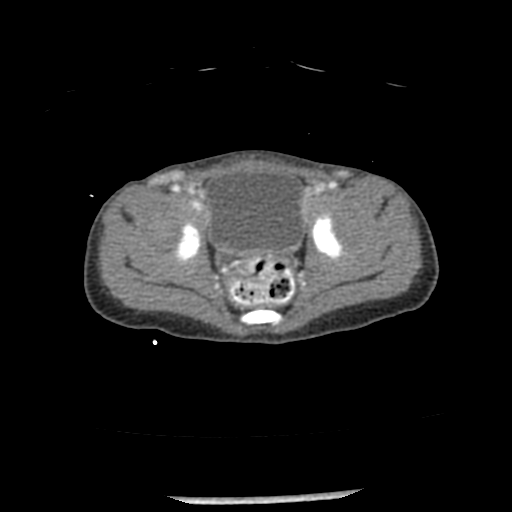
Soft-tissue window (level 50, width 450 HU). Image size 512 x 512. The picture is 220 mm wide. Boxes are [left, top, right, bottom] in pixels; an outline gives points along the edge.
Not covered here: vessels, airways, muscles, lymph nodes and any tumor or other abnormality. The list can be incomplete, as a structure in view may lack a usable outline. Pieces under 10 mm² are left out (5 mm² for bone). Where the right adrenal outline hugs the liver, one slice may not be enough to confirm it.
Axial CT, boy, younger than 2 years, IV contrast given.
Outlined structures:
| Structure | Location |
|---|---|
| Urinary bladder | outline 244,169 287,172 300,181 303,190 303,239 294,251 287,254 236,253 221,251 211,244 204,189 213,177 |
| Rectum | outline 240,255 270,255 291,262 295,270 295,292 292,299 286,305 279,307 239,308 233,306 224,291 221,269 227,259 |
| Bones | [178, 224, 199, 259]; [242, 309, 280, 323]; [312, 217, 340, 257] |
| Skin surface | outline 250,149 358,168 402,188 421,211 435,245 437,277 429,296 408,311 362,327 287,343 190,339 128,327 101,315 86,293 84,256 90,230 104,203 123,186 168,166 |